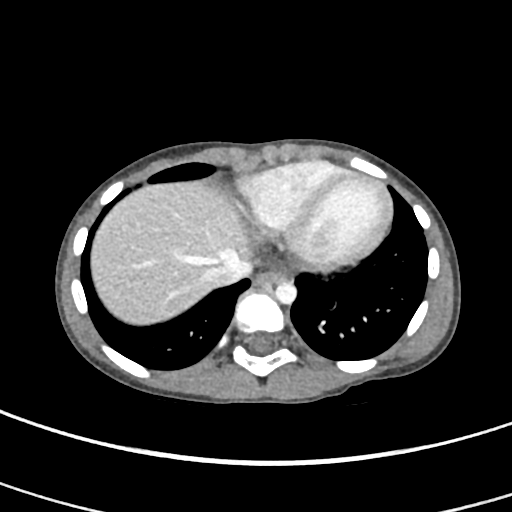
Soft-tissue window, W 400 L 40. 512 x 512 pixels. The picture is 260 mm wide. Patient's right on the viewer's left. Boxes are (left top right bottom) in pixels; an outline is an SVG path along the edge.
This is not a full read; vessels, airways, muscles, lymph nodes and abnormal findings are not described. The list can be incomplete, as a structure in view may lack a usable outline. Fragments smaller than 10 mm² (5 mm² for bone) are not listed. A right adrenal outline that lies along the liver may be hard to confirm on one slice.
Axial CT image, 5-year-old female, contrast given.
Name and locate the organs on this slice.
| Structure | Location |
|---|---|
| Vertebral canal | (250 338 270 354) |
| Right lung | outline M86 253L89 279L101 307L115 321L132 328H149L171 322L216 290L242 281H247L248 286L238 293L227 326L202 357L184 367L157 369L127 357L100 334L92 320L82 284Z; outline M183 164H206L212 167V171L207 175H204L202 177H194L192 179H174L171 181L151 180V178L159 172H163L169 168H175Z |
| Left lung | outline M394 191L413 211L425 239L427 276L421 300L401 334L382 351L364 359L327 357L307 343L292 320V305L298 297L296 282L301 277L327 284L377 266L379 262L375 261L368 267H361L392 232Z with a hole M334 295L338 306L332 312L323 310V306L333 305Z with a hole M321 319L327 320V334H321L313 325Z |
| Heart | outline M310 160H325L375 178L384 186L392 203L391 222L382 241L360 260L329 272L304 270L271 247L254 241L231 195L236 178L240 176Z |
| Esophagus | (255 272 287 284) |
| Liver | outline M180 183L203 184L228 198L249 238L250 258L225 264L214 288L169 317L149 323L124 320L107 306L94 280L92 253L98 230L112 209L134 192Z |
| Bone | (71 280 86 313); (73 228 87 255); (100 182 122 204); outline M103 346L112 349L122 356L138 364L148 373V375L146 377H140L126 371L109 358L103 350Z; outline M237 346L243 348L249 355L258 357H264L281 349H286L295 356V359L283 363L265 375H257L239 364L234 359L233 352Z; outline M252 294H264L275 302L283 318L282 327L280 329L274 331L256 329L249 332L240 329L236 317L238 305L247 296Z; outline M372 359L375 361L374 365L362 372H346L340 369L337 364L338 362L342 361H361Z; (351 157 386 178); (407 301 427 335); (414 205 430 228); (428 248 439 278) |
| Body surface (skin) | outline M297 138L329 140L365 150L401 172L434 205L451 237L460 279L459 315L453 335L442 352L411 373L370 381L339 395L307 403L203 405L181 402L133 389L92 365L76 349L64 329L55 286L63 238L87 198L127 165L165 148L197 142L252 143Z |